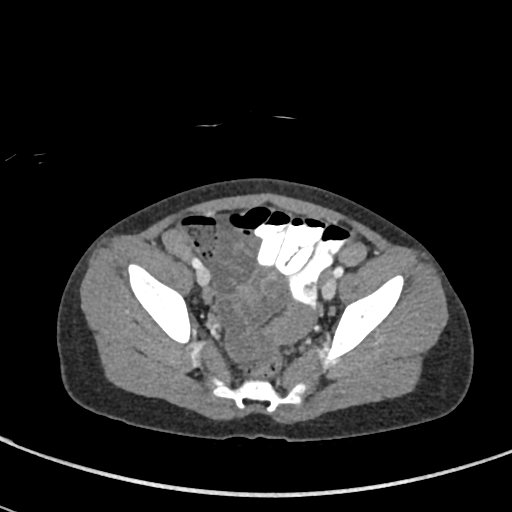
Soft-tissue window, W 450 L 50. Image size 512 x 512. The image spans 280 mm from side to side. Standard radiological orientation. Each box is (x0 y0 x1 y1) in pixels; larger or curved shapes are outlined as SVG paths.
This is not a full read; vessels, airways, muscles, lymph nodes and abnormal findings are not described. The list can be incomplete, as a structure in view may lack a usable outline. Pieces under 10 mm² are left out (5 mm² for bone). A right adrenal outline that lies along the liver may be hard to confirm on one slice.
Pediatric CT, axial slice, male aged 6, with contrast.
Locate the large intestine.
Outline M190 213H203L215 216L217 218L220 240L215 257L211 262L205 261L198 254L177 226V221L179 218Z; outline M275 350L278 351L282 356V364L278 374L271 378H255L246 377L244 375L243 368L245 364L255 362L265 354Z; about 6.8 cm² on this slice.
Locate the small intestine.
Outline M257 205L274 206L294 215L338 224L351 230L355 240L344 244L332 263L317 277L318 316L312 329L291 345L271 349L256 359L237 363L225 349V330L212 309L211 271L222 243L219 215Z; about 45.2 cm² on this slice.
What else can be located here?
- Skeleton: outline M131 264L144 269L160 283L181 296L186 306L190 325L187 341L182 343L170 337L140 303L130 283L128 267Z; outline M215 380L221 382L225 387L233 392L241 388L247 382H266L270 385L275 394L281 399L285 398L299 384H302L304 386V389L297 394L300 400L299 402L279 403L272 411H269L267 409L271 402L268 399L243 397L241 399L243 407L241 408L237 405L236 401L233 398L216 395L214 393V390L218 386Z; outline M398 275L403 279L401 291L388 314L357 345L338 356L334 363L330 361L326 364V357L345 309L350 304L373 293L388 280Z
- Outer skin contour: outline M251 177L294 181L339 194L395 224L431 253L459 297L472 335L471 379L456 407L432 421L394 431L332 441L288 442L200 439L152 431L88 411L70 396L59 368L56 322L62 293L83 253L112 225L150 204L205 184Z